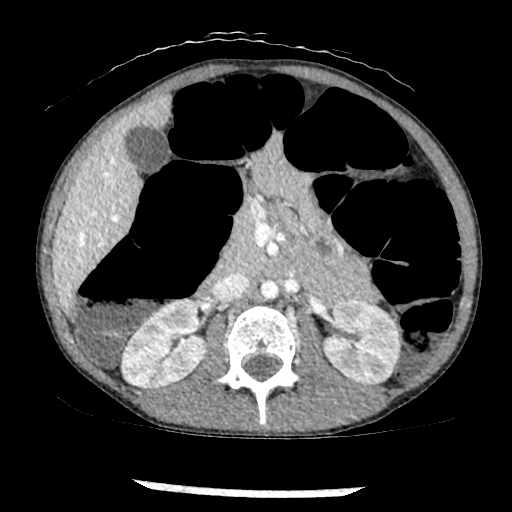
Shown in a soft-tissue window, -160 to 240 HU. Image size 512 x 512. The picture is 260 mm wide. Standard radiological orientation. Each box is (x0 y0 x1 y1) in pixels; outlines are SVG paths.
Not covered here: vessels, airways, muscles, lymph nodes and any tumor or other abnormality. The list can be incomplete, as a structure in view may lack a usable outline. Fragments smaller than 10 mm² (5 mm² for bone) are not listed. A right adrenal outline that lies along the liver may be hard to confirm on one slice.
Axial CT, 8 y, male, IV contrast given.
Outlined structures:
Spinal canal: outline M252 354H266L274 358L278 363V368L275 373L265 379H257L249 375L244 370L243 363L245 359Z. The liver is at outline M166 94L171 96V102L164 125L135 121L121 133V151L140 180L131 217L123 234L80 280L66 312L56 289L52 258L58 222L70 190L86 160L103 138L126 116Z. The gallbladder is at outline M136 123L149 124L158 128L163 133L167 142L169 156L165 163L153 171H142L138 169L132 164L124 152V133L129 126Z. Pancreas at outline M246 207L255 220L253 232L254 242L266 256L265 263L257 273H247L235 270L224 256V252L234 231L236 216L243 208Z. Duodenum at outline M223 260L229 263L230 269L215 281L212 286L211 292L207 298L203 300H198L195 296L197 291L218 264Z; (264 258 285 278). Small intestine at outline M276 135L286 163L308 181L311 196L334 236L337 252L341 256L353 254L364 262L375 301L345 299L325 305L296 278L283 253L291 241L274 221L250 172L252 157Z. Large intestine: outline M235 72L289 74L304 85L308 103L330 85L348 88L367 97L386 110L408 135L415 155L410 173L432 181L450 198L461 241L462 274L454 295V312L447 334L427 367L414 379L400 382L395 376L401 351L398 308L387 302L376 289L366 260L336 233L314 197L311 181L289 164L282 151L279 133L273 134L261 149L238 163L244 183L243 201L215 265L195 292L170 301L149 315L128 337L112 367L94 363L81 348L70 316L74 296L83 280L128 232L145 179L171 159L168 130L174 94L192 82Z. Right kidney: outline M179 300L193 302L197 312L192 325L185 332L172 337L170 348L173 349L192 336H198L204 343L200 360L191 371L171 383L158 387L130 384L121 371V360L128 342L150 317Z. Left kidney at outline M345 301L372 304L385 311L393 320L399 350L391 373L381 382L363 383L347 376L330 362L324 352V341L330 337L336 336L351 341H359L362 338L361 333L343 329L334 322L335 306Z. The bones are at outline M257 306L279 312L287 320L295 342L290 369L296 379L290 385H276L268 391L265 396L263 422L260 420L255 393L249 387H233L222 380L230 368V355L226 344L234 323L242 313Z with a hole M248 353H273L282 360L283 365L267 380L256 381L240 365L242 358Z. Skin surface: outline M217 58L306 59L334 66L418 119L446 150L465 182L475 211L481 245L480 287L471 327L455 359L434 383L374 423L327 437L306 439L213 437L161 429L132 413L81 374L61 351L50 330L37 284L36 242L44 201L58 168L88 129L117 104L164 76Z.